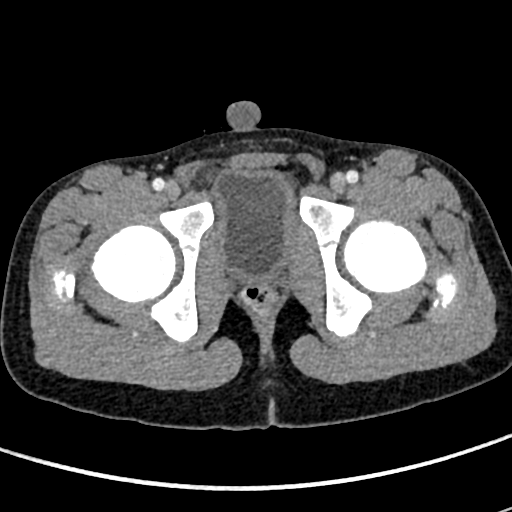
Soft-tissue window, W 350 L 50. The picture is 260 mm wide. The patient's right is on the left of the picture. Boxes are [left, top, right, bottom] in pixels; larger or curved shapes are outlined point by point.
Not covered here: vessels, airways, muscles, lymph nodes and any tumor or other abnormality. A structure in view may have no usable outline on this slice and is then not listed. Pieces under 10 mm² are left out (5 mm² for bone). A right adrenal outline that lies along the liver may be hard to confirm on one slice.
Transverse CT slice, 8-year-old boy, with contrast.
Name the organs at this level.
Urinary bladder, rectum, right proximal femur and left proximal femur.
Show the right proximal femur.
At [52, 269, 75, 302]; outline 132,224 142,224 157,230 169,242 175,256 175,270 168,287 157,297 139,302 127,302 109,294 101,287 91,270 92,260 99,247 114,233.
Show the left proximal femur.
Outline 373,221 392,221 400,224 416,239 426,263 425,274 416,284 400,291 375,291 364,287 350,275 343,257 346,240 354,229; [433, 273, 458, 309].
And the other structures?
Urinary bladder: outline 256,168 287,174 298,199 289,261 277,278 267,282 238,281 224,271 219,255 219,223 212,196 214,183 222,171
Rectum: [237, 285, 278, 321]
Other bones: outline 203,202 210,205 213,220 201,235 195,263 193,291 197,328 189,338 179,341 168,335 152,316 153,306 181,281 184,272 184,257 179,240 162,223 160,216 165,212; outline 304,197 332,202 353,210 353,216 341,231 335,246 335,266 343,279 369,298 371,306 355,330 347,335 337,334 326,324 324,263 316,235 300,214 300,202
Skin surface: outline 239,102 252,104 273,126 342,139 405,146 436,156 458,170 478,193 510,253 510,371 459,395 407,411 309,429 160,429 81,413 38,399 23,390 1,365 1,281 14,238 33,201 53,182 88,164 163,150 212,132 223,124 230,108